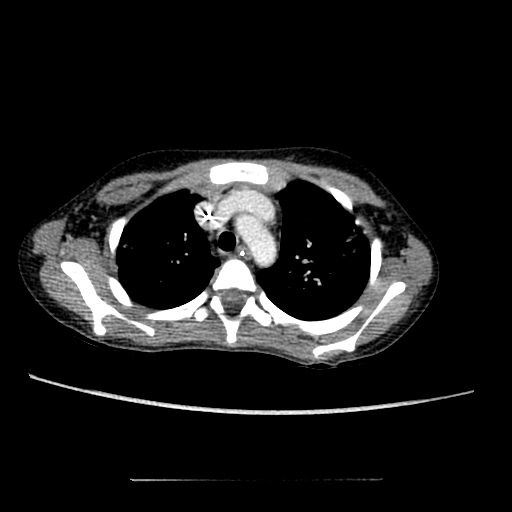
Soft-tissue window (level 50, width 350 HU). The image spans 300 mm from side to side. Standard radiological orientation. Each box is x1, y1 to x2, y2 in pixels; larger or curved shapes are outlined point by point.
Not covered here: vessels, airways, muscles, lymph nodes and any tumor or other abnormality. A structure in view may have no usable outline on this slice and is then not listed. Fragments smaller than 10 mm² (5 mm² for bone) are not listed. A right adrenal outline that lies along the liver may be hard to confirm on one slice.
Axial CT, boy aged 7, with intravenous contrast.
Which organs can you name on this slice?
Right lung, vertebral canal, esophagus and left lung.
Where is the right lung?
Outline [180, 190, 198, 196, 191, 210, 193, 218, 218, 265, 207, 284, 188, 301, 173, 307, 152, 307, 133, 299, 120, 280, 117, 261, 120, 239, 139, 212, 156, 200].
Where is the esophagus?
At x1=236 y1=245 x2=251 y2=260.
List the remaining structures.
Vertebral canal: outline [230, 288, 239, 290, 244, 294, 245, 302, 238, 311, 230, 311, 226, 309, 220, 301, 222, 293]
Left lung: outline [295, 181, 312, 184, 331, 196, 351, 216, 354, 225, 352, 236, 363, 235, 369, 246, 369, 274, 360, 294, 348, 307, 323, 319, 300, 319, 290, 315, 268, 297, 257, 279, 260, 271, 270, 268, 278, 260, 283, 219, 279, 194]
Bone: outline [63, 262, 74, 262, 79, 264, 91, 282, 95, 293, 102, 301, 111, 306, 121, 315, 150, 327, 153, 330, 153, 334, 150, 335, 135, 324, 130, 325, 121, 321, 113, 314, 106, 314, 101, 318, 100, 322, 105, 328, 105, 331, 102, 334, 96, 333, 94, 330, 92, 311, 82, 297, 76, 283, 61, 268, 61, 264]; x1=109 y1=219 x2=124 y2=250; outline [110, 278, 113, 278, 118, 282, 127, 295, 130, 305, 123, 304, 114, 295, 109, 284]; outline [204, 292, 206, 294, 206, 297, 204, 301, 196, 308, 197, 310, 203, 309, 206, 313, 205, 317, 200, 321, 196, 318, 194, 311, 188, 317, 173, 320, 151, 319, 148, 317, 149, 314, 182, 306, 195, 299]; outline [234, 162, 253, 163, 265, 167, 266, 172, 271, 178, 271, 181, 268, 184, 255, 181, 215, 183, 209, 175, 211, 168, 214, 166]; outline [262, 293, 281, 311, 303, 322, 328, 320, 354, 308, 360, 307, 361, 309, 343, 327, 323, 334, 313, 334, 301, 328, 297, 323, 276, 323, 272, 317, 267, 325, 263, 325, 249, 313, 238, 323, 235, 341, 229, 342, 227, 340, 224, 322, 219, 319, 218, 313, 210, 305, 212, 298, 214, 296, 218, 297, 223, 309, 222, 313, 225, 315, 230, 314, 237, 316, 250, 297, 254, 299, 254, 303, 259, 309, 268, 314, 269, 312, 260, 301, 260, 295]; outline [230, 260, 239, 260, 246, 266, 253, 281, 253, 284, 255, 286, 253, 290, 241, 289, 234, 286, 218, 289, 215, 289, 213, 287, 223, 266, 226, 262]; outline [360, 330, 361, 331, 355, 341, 354, 348, 350, 351, 345, 349, 332, 349, 324, 351, 318, 354, 317, 356, 313, 353, 313, 350, 318, 346, 333, 344, 345, 340, 353, 336]; x1=329 y1=188 x2=351 y2=208; outline [399, 281, 403, 282, 405, 285, 403, 291, 394, 296, 363, 326, 382, 300, 388, 288, 393, 283]; outline [375, 240, 377, 240, 380, 245, 381, 262, 375, 280, 372, 283, 371, 248]
Body surface (skin): outline [291, 146, 326, 148, 363, 164, 404, 208, 435, 252, 438, 278, 428, 305, 417, 320, 380, 353, 334, 366, 303, 366, 260, 353, 203, 349, 129, 353, 96, 343, 60, 324, 42, 309, 27, 289, 20, 274, 18, 256, 28, 232, 124, 160, 170, 148, 237, 150]